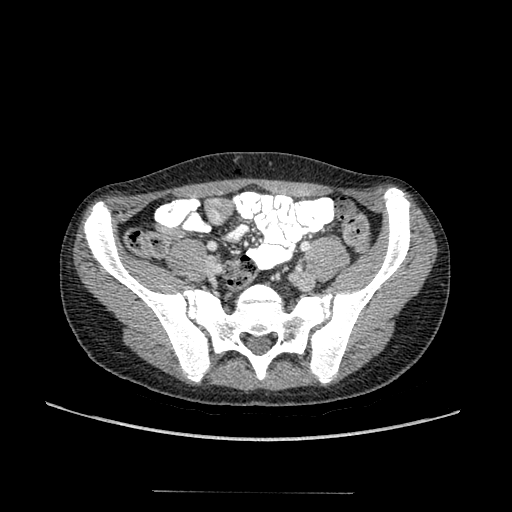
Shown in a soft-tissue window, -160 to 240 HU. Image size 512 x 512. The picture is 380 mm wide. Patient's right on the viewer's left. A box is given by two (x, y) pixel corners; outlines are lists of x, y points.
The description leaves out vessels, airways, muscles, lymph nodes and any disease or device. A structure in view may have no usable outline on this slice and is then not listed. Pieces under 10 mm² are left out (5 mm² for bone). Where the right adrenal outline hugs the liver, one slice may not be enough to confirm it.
CT, axial slice, 15-year-old male, with intravenous and oral contrast.
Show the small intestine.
Outline (247, 190) (288, 195) (293, 200) (328, 197) (332, 202) (333, 217) (296, 243) (290, 262) (273, 270) (260, 271) (250, 284) (232, 293) (222, 282) (223, 265) (249, 246) (258, 246) (263, 240) (261, 231) (254, 226) (237, 243) (228, 243) (225, 236) (239, 224) (238, 217) (232, 215) (208, 233) (172, 235) (155, 226) (154, 212) (159, 205) (173, 199) (225, 198).
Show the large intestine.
Outline (130, 228) (139, 228) (168, 235) (171, 240) (171, 246) (168, 253) (163, 259) (149, 259) (133, 254) (125, 247) (121, 239) (122, 235); outline (343, 195) (350, 197) (367, 219) (370, 232) (370, 245) (368, 251) (365, 253) (358, 253) (345, 241) (340, 222) (333, 213) (335, 199).
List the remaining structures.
Skeleton: outline (98, 202) (102, 202) (109, 212) (121, 264) (150, 291) (182, 295) (186, 290) (203, 290) (215, 296) (224, 312) (231, 315) (237, 309) (241, 294) (260, 284) (278, 295) (281, 310) (287, 314) (303, 297) (321, 298) (331, 294) (330, 313) (309, 329) (302, 353) (278, 353) (267, 365) (264, 377) (259, 379) (246, 355) (234, 349) (219, 353) (214, 350) (210, 333) (188, 315) (190, 304) (185, 295) (186, 317) (204, 335) (209, 360) (200, 379) (194, 381) (182, 368) (154, 311) (94, 256) (84, 226) with a hole (242, 331) (254, 337) (274, 331) (278, 340) (269, 351) (258, 356) (240, 341); outline (391, 188) (400, 190) (409, 203) (408, 249) (396, 270) (361, 309) (337, 371) (329, 381) (322, 382) (310, 367) (311, 338) (332, 318) (335, 296) (363, 289) (381, 268) (389, 241) (387, 199) (384, 195)
Outer skin contour: outline (226, 152) (294, 154) (362, 174) (396, 178) (413, 188) (427, 203) (447, 240) (449, 294) (435, 336) (409, 369) (389, 384) (351, 399) (311, 405) (230, 407) (191, 403) (156, 393) (110, 373) (90, 358) (68, 323) (60, 296) (60, 250) (74, 213) (91, 193) (104, 186) (133, 180) (193, 158)